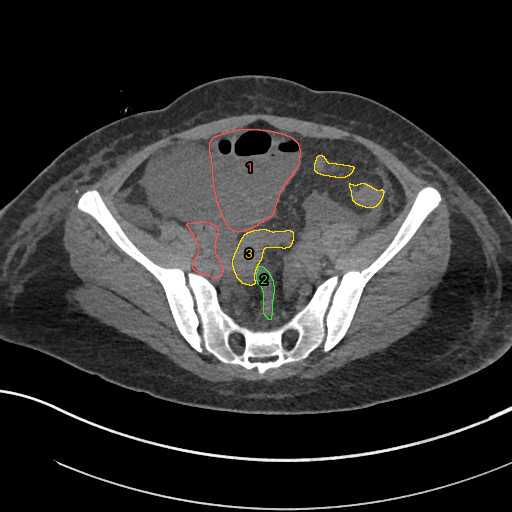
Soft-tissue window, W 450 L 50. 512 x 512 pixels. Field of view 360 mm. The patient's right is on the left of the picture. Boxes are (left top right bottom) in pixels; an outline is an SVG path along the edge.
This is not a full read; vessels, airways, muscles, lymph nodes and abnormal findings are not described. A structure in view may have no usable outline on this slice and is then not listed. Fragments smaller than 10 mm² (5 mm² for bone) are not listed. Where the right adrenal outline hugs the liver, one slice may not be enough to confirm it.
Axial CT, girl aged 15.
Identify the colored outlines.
1: small intestine
2: rectum
3: large intestine
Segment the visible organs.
- Small intestine: (186 221 223 278); outline M238 129L285 134L292 137L300 149L299 164L282 188L273 214L244 231L229 228L220 213L209 152L212 137Z
- Large intestine: outline M259 229H266L273 232L290 230L293 232V240L289 247H266L263 250L261 260L257 265L254 274L255 283L249 285L242 283L236 277L232 266V259L243 235L247 232Z; (314 155 354 177); (349 183 384 207)
- Rectum: (256 266 274 319)
- Bones: outline M91 191L98 193L123 233L143 255L160 267L180 269L183 272L185 285L191 296L193 310L198 322L195 330L199 337L201 351L194 348L178 329L161 282L143 264L124 251L91 214L78 207L80 198Z; outline M189 274L206 279L215 290L219 309L240 329L252 333L278 331L308 305L323 283L335 276L337 279L323 313V334L318 344L300 360L287 361L261 373L257 366L247 368L238 363H227L207 349L204 324Z with a hole M288 329L298 333L295 345L288 351L281 345V336Z with a hole M234 331L244 337V352L239 356L228 344V337Z with a hole M276 355L273 362H250L248 359Z; outline M429 187L439 194L438 204L427 214L406 243L365 283L346 332L335 345L325 350L328 334L326 320L342 278L350 271L360 273L368 268L386 250L398 233L418 194Z
- Skin surface: outline M250 75L282 78L314 90L348 92L378 102L442 144L485 185L511 216L509 351L462 379L416 395L351 411L263 415L202 409L159 399L115 385L41 351L0 339L1 206L15 198L67 148L95 130L128 114L162 108L207 82Z